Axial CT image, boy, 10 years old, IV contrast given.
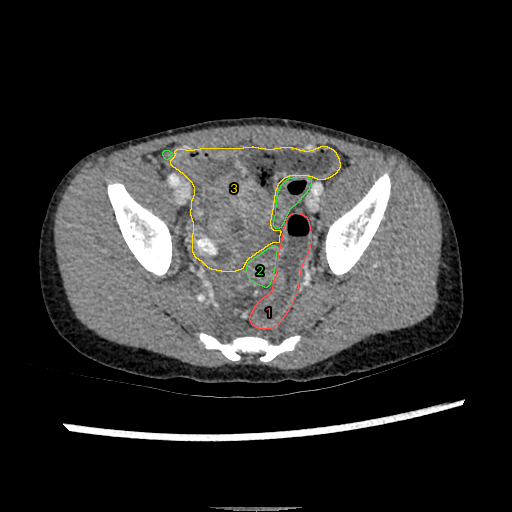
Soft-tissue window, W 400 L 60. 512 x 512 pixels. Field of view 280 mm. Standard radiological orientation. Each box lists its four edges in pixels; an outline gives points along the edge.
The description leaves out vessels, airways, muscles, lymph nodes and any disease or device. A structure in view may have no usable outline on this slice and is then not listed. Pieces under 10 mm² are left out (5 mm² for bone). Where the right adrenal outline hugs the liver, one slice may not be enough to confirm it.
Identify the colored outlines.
1: rectum
2: large bowel
3: small bowel
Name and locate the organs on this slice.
Small bowel: outline (252, 146) (266, 149) (292, 147) (305, 151) (327, 146) (336, 152) (340, 167) (325, 179) (307, 175) (285, 177) (275, 191) (270, 220) (271, 227) (281, 231) (279, 242) (257, 252) (241, 269) (211, 269) (192, 252) (190, 209) (194, 187) (170, 164) (170, 160) (176, 149)
Large bowel: left=162, top=150, right=172, bottom=159; left=246, top=245, right=277, bottom=287; outline (293, 177) (310, 178) (311, 184) (307, 192) (289, 210) (281, 227) (275, 228) (273, 226) (273, 220) (275, 214) (277, 192) (280, 185) (286, 179)
Rectum: outline (292, 213) (306, 216) (311, 231) (311, 243) (301, 267) (297, 293) (288, 311) (277, 325) (271, 328) (258, 328) (251, 324) (249, 317) (257, 302) (272, 289) (284, 225) (287, 217)
Bone: outline (115, 183) (122, 184) (138, 204) (166, 225) (171, 237) (172, 256) (165, 273) (158, 275) (147, 270) (128, 247) (107, 192) (108, 186); outline (201, 333) (211, 336) (221, 344) (230, 345) (235, 339) (242, 337) (258, 337) (265, 340) (269, 345) (273, 346) (277, 346) (286, 339) (293, 336) (299, 336) (299, 339) (292, 350) (279, 353) (267, 362) (260, 359) (266, 354) (263, 350) (242, 351) (239, 349) (235, 352) (240, 358) (238, 360) (230, 360) (219, 349) (206, 348) (205, 344) (200, 339); outline (384, 174) (387, 174) (390, 181) (390, 193) (383, 217) (358, 260) (346, 272) (336, 274) (331, 270) (326, 258) (327, 233) (331, 225) (352, 209)
Body surface (skin): outline (245, 117) (298, 120) (373, 140) (400, 151) (428, 176) (449, 211) (462, 272) (461, 318) (446, 342) (390, 365) (318, 381) (203, 383) (187, 379) (150, 379) (118, 371) (86, 357) (62, 337) (48, 315) (42, 296) (39, 245) (48, 205) (67, 172) (90, 153) (113, 144) (200, 122)